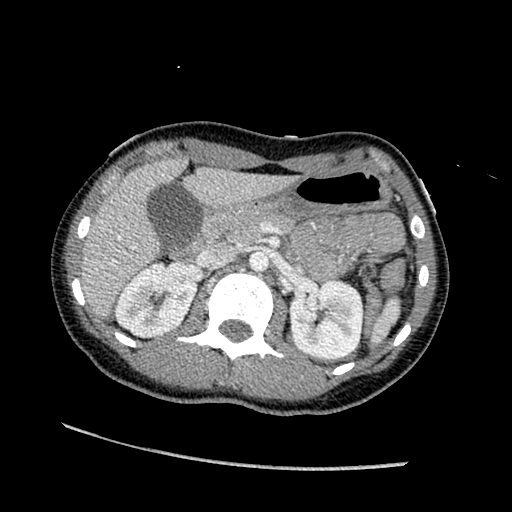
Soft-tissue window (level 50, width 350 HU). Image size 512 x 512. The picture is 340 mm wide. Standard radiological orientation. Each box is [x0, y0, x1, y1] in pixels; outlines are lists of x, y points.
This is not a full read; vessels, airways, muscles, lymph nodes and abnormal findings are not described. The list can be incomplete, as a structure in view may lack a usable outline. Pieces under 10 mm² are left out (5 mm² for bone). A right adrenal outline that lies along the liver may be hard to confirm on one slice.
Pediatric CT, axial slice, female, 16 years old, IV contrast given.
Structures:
The liver is at outline 165,158 183,158 187,165 175,178 155,185 145,196 144,210 160,245 159,253 125,282 108,317 99,320 92,312 81,284 82,254 92,223 108,194 123,178 146,163; outline 197,166 250,174 300,175 300,177 283,189 260,197 222,205 205,206 182,181 186,176 193,174. Right kidney at outline 157,262 180,270 194,281 197,288 184,317 175,328 155,337 140,337 119,324 114,309 130,280 138,272. Gallbladder at outline 167,182 178,182 184,186 198,200 203,209 203,218 197,238 191,243 174,250 162,246 146,211 149,192. The duodenum is at outline 263,200 273,200 275,203 275,209 248,210 237,214 232,218 225,233 219,239 203,246 190,262 175,261 170,257 171,254 190,246 200,237 202,234 204,220 208,214 218,210. Spinal canal at [219, 318, 251, 341]. Pancreas at outline 266,211 277,212 293,220 295,224 292,230 288,234 285,234 279,227 275,226 270,219 262,219 258,223 261,231 261,236 255,242 242,244 232,238 230,234 230,226 238,216 247,213. Stomach at outline 355,169 372,169 385,178 392,191 392,199 388,206 382,209 312,213 293,217 287,215 278,203 278,196 301,178. Left kidney: outline 331,280 342,281 359,294 362,304 361,331 357,345 348,354 321,359 296,347 292,334 290,306 298,296 316,292. The small intestine is at outline 374,211 390,211 400,219 405,232 405,244 401,250 382,257 364,253 342,275 328,279 313,279 301,269 291,246 291,234 298,222 311,217. The large intestine is at outline 399,257 403,257 405,259 405,277 403,287 397,293 388,295 383,300 377,318 367,338 365,338 365,285 368,282 378,281 380,279 382,267 390,260. The spleen is at outline 392,296 397,296 399,298 399,315 395,323 389,328 382,342 376,348 374,348 369,343 372,331 382,312 386,301. Bones at [72, 279, 84, 304]; [78, 217, 89, 237]; [115, 332, 135, 346]; outline 244,274 260,279 270,291 273,305 263,338 274,351 282,355 281,357 271,353 266,353 262,357 258,353 253,353 232,359 219,347 178,339 196,336 205,331 209,322 207,303 217,283 223,278 with a hole 229,318 238,318 248,323 253,335 239,343 231,342 218,330 218,326; [333, 363, 353, 374]; [393, 324, 410, 345]; [411, 216, 424, 237]; [419, 266, 428, 286]. The skin surface is at outline 192,120 220,122 272,136 364,132 388,141 407,159 433,204 447,254 449,288 441,318 428,346 414,365 386,389 348,409 313,416 269,415 230,403 172,403 111,379 73,341 58,311 50,277 52,244 62,215 84,182 123,141 154,126.